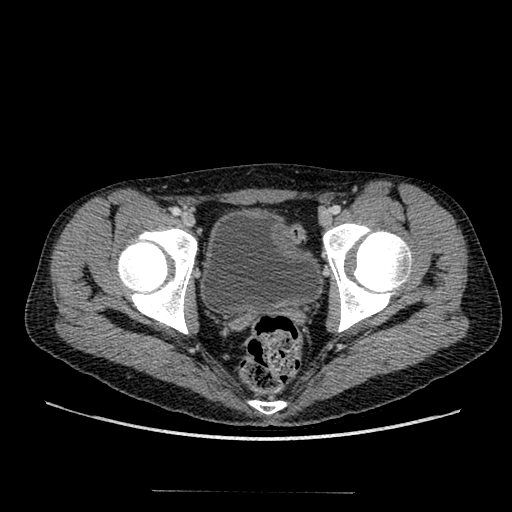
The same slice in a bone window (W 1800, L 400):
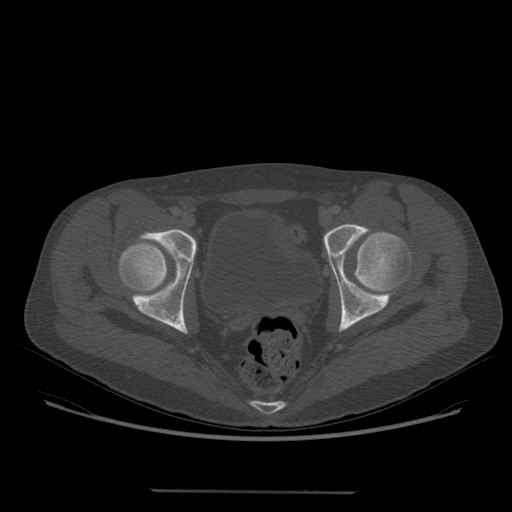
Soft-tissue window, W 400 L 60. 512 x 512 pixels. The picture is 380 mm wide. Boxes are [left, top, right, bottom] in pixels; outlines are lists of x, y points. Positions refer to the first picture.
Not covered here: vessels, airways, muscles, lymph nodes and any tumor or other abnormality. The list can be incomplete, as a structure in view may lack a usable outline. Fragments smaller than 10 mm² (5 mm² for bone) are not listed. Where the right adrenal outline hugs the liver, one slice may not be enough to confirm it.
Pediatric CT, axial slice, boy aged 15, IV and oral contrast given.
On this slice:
| Organ or tissue | Where |
|---|---|
| Head of the right femur | [118, 243, 165, 291]; area 10.3 cm² |
| Bladder | outline 244,209 265,210 279,215 278,234 283,245 312,259 319,268 323,291 318,300 302,305 229,313 215,311 202,300 201,279 214,225 222,215; area 51.8 cm² |
| Rectum | outline 265,313 290,316 303,335 301,368 289,384 275,395 252,391 237,377 237,361 245,352 244,343 252,333 252,322 257,316; area 23.5 cm² |
| Large bowel | [285, 222, 306, 244]; area 2.3 cm² |
| Head of the left femur | outline 380,231 388,232 400,238 407,246 411,258 410,269 405,279 398,285 385,290 376,290 365,286 354,273 357,265 358,248 367,236; area 14.6 cm² |
| Remaining bones | outline 173,228 183,230 196,242 193,265 183,298 183,317 187,329 185,333 141,312 132,300 132,296 137,291 145,292 155,288 166,276 166,260 163,254 151,243 142,242 140,236 145,232; [250, 400, 285, 413]; outline 348,223 365,226 369,231 360,236 346,252 343,261 346,277 358,286 362,284 376,291 388,290 390,296 382,309 340,331 338,329 340,296 323,239 327,231 |
| Body surface (skin) | outline 249,164 297,164 330,170 379,172 421,180 445,192 469,219 497,289 501,323 491,347 460,370 381,407 302,431 262,431 214,425 134,399 73,369 31,339 26,329 26,302 48,233 68,206 91,192 119,182 |